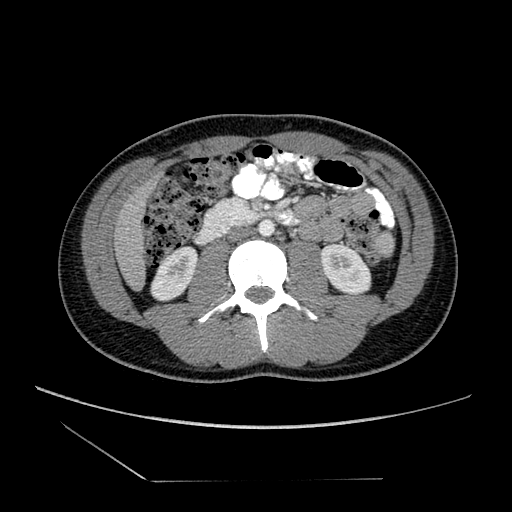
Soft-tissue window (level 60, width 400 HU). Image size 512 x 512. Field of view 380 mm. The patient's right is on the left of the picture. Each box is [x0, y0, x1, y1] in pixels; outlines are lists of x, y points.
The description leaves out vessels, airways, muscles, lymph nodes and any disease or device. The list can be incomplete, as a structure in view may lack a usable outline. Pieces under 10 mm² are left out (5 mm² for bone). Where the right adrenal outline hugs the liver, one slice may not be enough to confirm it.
Axial CT image, male, 15 years old, with intravenous and oral contrast.
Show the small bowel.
Outline 253,142 265,142 287,152 351,164 386,198 395,224 384,227 371,215 355,215 344,221 342,236 336,241 315,242 302,238 298,233 301,220 292,205 311,195 336,197 341,193 328,187 297,183 285,195 274,200 238,196 231,182 248,162 247,147.
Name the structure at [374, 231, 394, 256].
Spleen.
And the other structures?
- Liver: outline 157,172 160,172 159,177 149,194 141,218 144,282 141,289 136,291 128,284 118,265 114,251 114,231 124,202 139,186
- Large bowel: outline 236,150 243,152 247,162 230,178 230,190 203,211 194,237 170,250 157,267 149,271 144,255 144,215 163,174 193,158 224,155; [345, 216, 380, 265]
- Right kidney: [150, 246, 197, 300]
- Duodenum: outline 227,197 236,197 245,201 255,212 289,208 298,219 299,224 295,227 288,227 274,219 261,218 252,223 238,226 207,243 196,243 194,240 202,224 203,215 217,202
- Left kidney: [320, 244, 370, 294]
- Bone: outline 251,241 272,244 283,253 286,278 282,283 282,289 296,302 295,305 283,302 266,317 267,347 265,349 260,343 256,319 251,313 243,311 238,305 221,307 235,292 228,270 230,257 236,248 with a hole 255,285 270,287 274,295 260,304 250,301 244,293
- Body surface (skin): outline 216,114 309,114 330,118 387,140 418,166 445,209 457,252 457,281 451,307 438,332 418,353 385,371 337,381 296,381 259,376 227,383 190,383 116,363 99,353 80,335 66,312 58,281 60,243 77,199 96,174 127,147 170,126